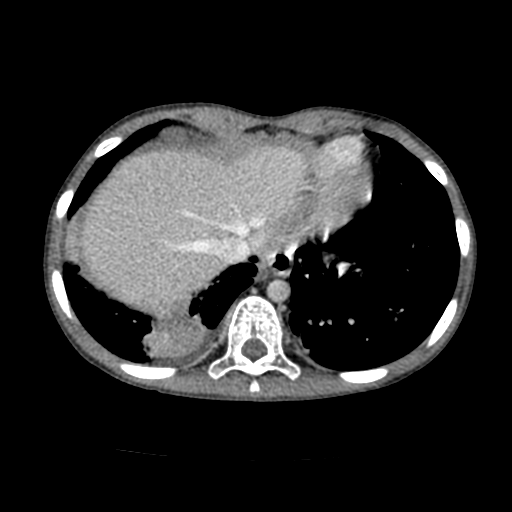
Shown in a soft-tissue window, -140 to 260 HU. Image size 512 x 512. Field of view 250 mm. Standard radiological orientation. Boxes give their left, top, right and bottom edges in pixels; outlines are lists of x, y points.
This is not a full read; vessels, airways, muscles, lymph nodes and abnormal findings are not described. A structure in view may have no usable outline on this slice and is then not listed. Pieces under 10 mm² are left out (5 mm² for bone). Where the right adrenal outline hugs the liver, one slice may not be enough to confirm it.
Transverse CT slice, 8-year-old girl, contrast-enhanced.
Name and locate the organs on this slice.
Right lung at outline (67, 272) (84, 281) (85, 289) (100, 294) (126, 310) (136, 312) (149, 319) (150, 328) (138, 342) (143, 353) (141, 361) (133, 361) (114, 353) (84, 326) (74, 310) (66, 290) (64, 278); outline (159, 123) (162, 125) (152, 135) (118, 158) (91, 189) (85, 200) (73, 212) (70, 212) (70, 205) (74, 199) (74, 196) (86, 175) (97, 160) (125, 142) (139, 130); outline (238, 264) (252, 264) (255, 267) (255, 272) (248, 276) (251, 279) (251, 282) (237, 294) (215, 326) (209, 327) (202, 320) (200, 310) (198, 309) (195, 312) (192, 312) (190, 307) (192, 303) (197, 300) (199, 302) (197, 307) (199, 308) (202, 305) (209, 288) (219, 284) (223, 280) (230, 280) (232, 278) (232, 274) (226, 273) (233, 266). The liver is at outline (272, 143) (290, 145) (303, 159) (304, 199) (285, 216) (238, 233) (216, 245) (223, 267) (204, 283) (171, 306) (154, 312) (115, 296) (91, 276) (82, 254) (84, 218) (90, 203) (122, 163) (152, 150) (188, 151) (229, 159). Spinal canal: left=242, top=339, right=266, bottom=357. Esophagus at left=264, top=248, right=293, bottom=277. Left lung: outline (371, 133) (399, 144) (445, 191) (459, 248) (457, 277) (439, 318) (412, 349) (373, 367) (335, 369) (318, 362) (304, 344) (302, 333) (292, 330) (290, 275) (296, 264) (303, 266) (298, 249) (309, 244) (318, 248) (326, 244) (370, 207) (374, 191) (384, 175) (380, 145) (369, 136) with a hole (321, 248) (355, 261) (364, 269) (364, 276) (349, 274) (337, 280) (331, 268) (326, 270) (321, 265) with a hole (389, 307) (395, 310) (404, 308) (396, 322) (393, 321) (395, 314) (387, 309) with a hole (321, 317) (330, 317) (332, 325) (319, 326) (317, 322). Heart: outline (353, 134) (362, 137) (371, 159) (369, 200) (335, 228) (321, 235) (305, 238) (304, 230) (310, 208) (308, 178) (312, 156) (324, 144). Skeleton at left=52, top=271, right=70, bottom=316; left=56, top=190, right=72, bottom=217; left=95, top=137, right=120, bottom=156; left=122, top=364, right=172, bottom=379; outline (250, 296) (265, 300) (275, 311) (281, 331) (282, 352) (299, 369) (299, 373) (293, 379) (275, 368) (261, 373) (229, 369) (216, 378) (210, 375) (208, 371) (210, 364) (224, 356) (228, 350) (229, 325) (236, 307) with a hole (250, 337) (258, 337) (268, 348) (268, 353) (253, 363) (240, 351) (243, 343); left=250, top=382, right=259, bottom=391; left=342, top=368, right=385, bottom=383; left=425, top=161, right=446, bottom=184; outline (453, 300) (456, 303) (456, 309) (451, 321) (444, 332) (435, 342) (430, 345) (428, 343) (434, 328) (449, 303); left=456, top=219, right=469, bottom=254. Outer skin contour at outline (185, 102) (216, 103) (259, 114) (283, 114) (316, 106) (351, 108) (392, 120) (427, 145) (447, 168) (470, 218) (475, 237) (475, 265) (469, 298) (455, 331) (444, 347) (422, 367) (389, 385) (329, 398) (282, 402) (197, 399) (151, 391) (125, 383) (83, 357) (61, 328) (46, 292) (43, 250) (50, 211) (74, 168) (110, 126) (147, 108).